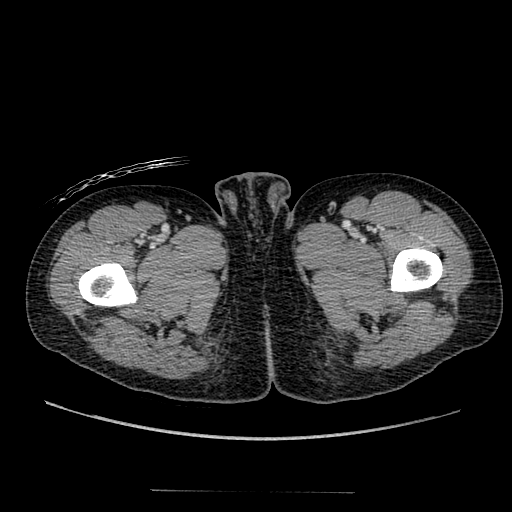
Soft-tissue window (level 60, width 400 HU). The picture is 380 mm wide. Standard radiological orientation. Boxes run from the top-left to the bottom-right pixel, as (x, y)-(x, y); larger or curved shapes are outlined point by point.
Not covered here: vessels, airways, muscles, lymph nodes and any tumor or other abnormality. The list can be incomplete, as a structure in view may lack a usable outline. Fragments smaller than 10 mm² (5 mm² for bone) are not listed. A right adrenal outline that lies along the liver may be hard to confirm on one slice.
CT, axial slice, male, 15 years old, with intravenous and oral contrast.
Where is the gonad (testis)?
At (267, 181)-(286, 200).
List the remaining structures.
- Bones: (78, 263)-(136, 306); (390, 248)-(442, 291)
- Skin surface: outline (248, 172) (280, 176) (294, 196) (331, 178) (374, 172) (410, 176) (441, 190) (473, 219) (493, 254) (503, 300) (496, 330) (482, 344) (451, 357) (400, 389) (338, 403) (309, 403) (277, 391) (246, 403) (176, 401) (123, 387) (50, 351) (38, 341) (26, 312) (28, 271) (43, 236) (72, 201) (101, 186) (154, 184) (179, 188) (210, 202) (222, 180)